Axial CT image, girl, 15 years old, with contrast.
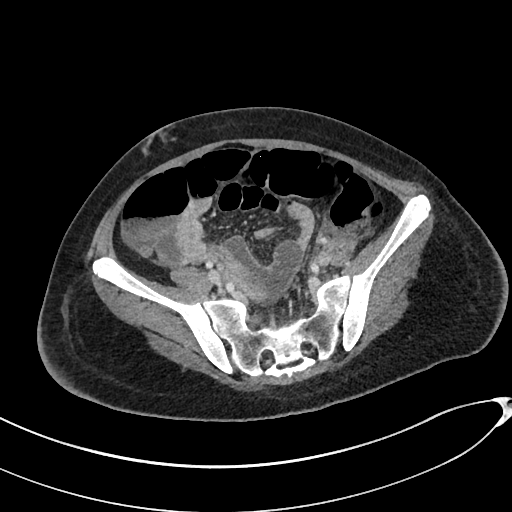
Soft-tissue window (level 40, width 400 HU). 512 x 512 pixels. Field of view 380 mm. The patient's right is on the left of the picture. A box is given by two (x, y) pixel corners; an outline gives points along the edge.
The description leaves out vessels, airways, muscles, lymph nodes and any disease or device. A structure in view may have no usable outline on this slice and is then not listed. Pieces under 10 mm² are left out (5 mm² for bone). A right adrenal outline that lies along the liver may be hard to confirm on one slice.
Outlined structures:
Large intestine at outline (175, 165) (183, 166) (185, 171) (189, 195) (186, 207) (174, 223) (152, 241) (138, 247) (128, 245) (120, 236) (120, 213) (125, 200) (144, 179); outline (271, 147) (314, 150) (350, 163) (368, 179) (383, 205) (384, 215) (376, 230) (365, 240) (338, 241) (322, 227) (324, 203) (321, 200) (277, 195) (255, 184) (247, 174) (250, 159) (257, 149). Small intestine at outline (230, 146) (252, 151) (246, 175) (254, 185) (275, 196) (300, 201) (314, 213) (313, 231) (299, 270) (286, 291) (269, 305) (244, 294) (211, 260) (164, 269) (133, 250) (147, 246) (165, 234) (188, 206) (190, 193) (185, 162) (209, 150). The bones are at outline (417, 196) (424, 196) (429, 202) (427, 216) (377, 271) (369, 291) (363, 328) (356, 342) (348, 350) (344, 347) (343, 317) (340, 316) (335, 324) (337, 335) (331, 352) (322, 359) (317, 343) (302, 341) (299, 351) (313, 363) (290, 375) (266, 373) (276, 362) (271, 349) (265, 349) (257, 361) (261, 372) (257, 375) (247, 373) (234, 360) (232, 346) (224, 338) (221, 342) (231, 371) (223, 371) (207, 357) (178, 311) (132, 293) (93, 270) (97, 260) (110, 258) (145, 286) (171, 300) (202, 306) (211, 300) (236, 300) (245, 307) (245, 324) (250, 329) (278, 330) (312, 315) (318, 308) (318, 289) (325, 283) (343, 276) (351, 280) (363, 273) (388, 242) (409, 201). Skin surface at outline (260, 106) (304, 110) (354, 126) (411, 156) (442, 182) (488, 238) (509, 279) (509, 299) (490, 340) (475, 353) (444, 361) (355, 399) (317, 411) (273, 419) (196, 421) (149, 417) (117, 411) (65, 389) (51, 376) (40, 356) (38, 319) (60, 244) (90, 193) (125, 153) (156, 130) (199, 114).